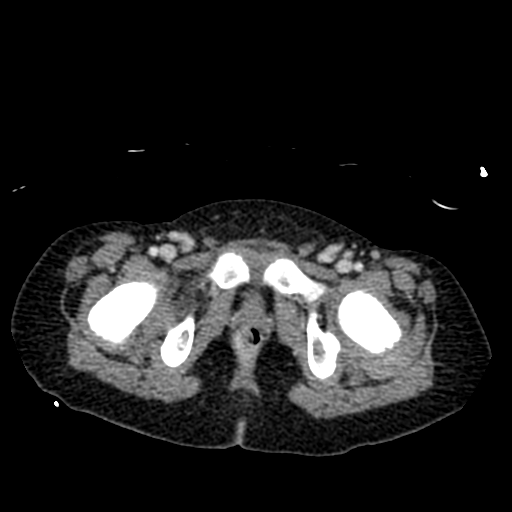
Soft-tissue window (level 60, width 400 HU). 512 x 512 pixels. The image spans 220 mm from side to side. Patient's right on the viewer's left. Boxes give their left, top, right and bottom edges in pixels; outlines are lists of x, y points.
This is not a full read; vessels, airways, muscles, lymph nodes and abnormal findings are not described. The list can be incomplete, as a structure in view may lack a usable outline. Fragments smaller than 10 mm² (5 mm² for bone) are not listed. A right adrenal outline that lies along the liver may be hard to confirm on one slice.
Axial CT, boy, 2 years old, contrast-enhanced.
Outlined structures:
- Rectum: left=231, top=321, right=268, bottom=361
- Right proximal femur: outline (135, 281) (147, 281) (158, 289) (157, 299) (148, 315) (132, 329) (122, 344) (108, 341) (93, 332) (87, 321) (93, 305) (119, 285)
- Left proximal femur: outline (355, 290) (364, 290) (373, 295) (399, 326) (401, 338) (387, 351) (379, 354) (371, 353) (347, 336) (338, 324) (338, 306) (345, 295)
- Other bones: left=160, top=317, right=194, bottom=367; left=210, top=252, right=249, bottom=288; outline (277, 259) (287, 259) (293, 262) (307, 278) (321, 286) (323, 291) (312, 300) (309, 300) (299, 292) (288, 294) (279, 291) (264, 279) (264, 273) (266, 269); left=307, top=313, right=340, bottom=379
- Skin surface: outline (242, 198) (278, 200) (308, 208) (378, 244) (416, 251) (445, 266) (471, 302) (488, 344) (485, 366) (465, 401) (445, 418) (408, 435) (339, 454) (312, 456) (169, 443) (78, 411) (49, 394) (34, 380) (18, 349) (12, 314) (28, 273) (57, 238) (73, 228) (93, 222) (162, 221) (213, 202)